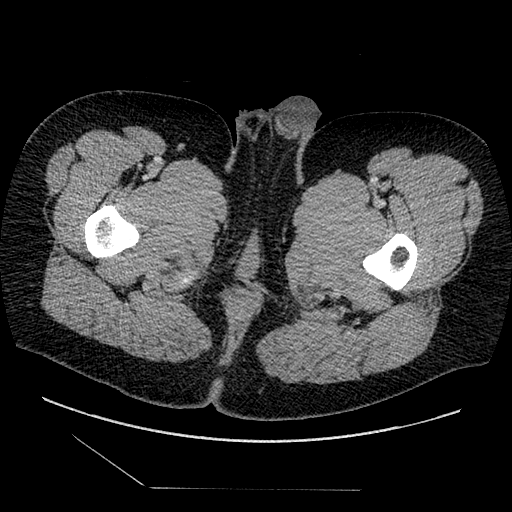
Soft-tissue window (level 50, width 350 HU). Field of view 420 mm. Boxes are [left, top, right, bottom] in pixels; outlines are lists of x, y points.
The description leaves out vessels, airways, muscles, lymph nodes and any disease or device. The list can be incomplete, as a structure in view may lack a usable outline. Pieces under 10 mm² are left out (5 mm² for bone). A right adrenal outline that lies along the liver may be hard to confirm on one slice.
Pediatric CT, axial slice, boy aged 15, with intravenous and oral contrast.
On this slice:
[{"structure": "gonad", "location": ["outline 294,96 303,96 310,98 316,104 318,111 317,117 311,127 305,131 298,133 290,133 284,130 278,124 273,114 273,109 279,103"], "area": "area 8.8 cm²"},
{"structure": "upper right femur", "location": ["outline 108,205 137,230 139,237 137,242 133,245 110,255 98,257 93,255 87,247 85,224 86,220 92,214"], "area": "area 13.2 cm²"},
{"structure": "upper left femur", "location": ["outline 396,234 403,234 408,237 415,245 417,254 413,272 407,283 400,289 395,289 365,269 362,265 366,256 380,250 384,244"], "area": "area 13.2 cm²"},
{"structure": "body surface (skin)", "location": ["outline 109,90 140,90 187,98 208,106 230,124 245,110 270,108 292,96 303,96 316,105 325,122 364,112 423,112 448,118 473,131 483,141 491,157 510,221 510,289 499,332 487,360 438,377 390,399 345,413 293,421 250,421 230,417 209,407 172,409 139,401 22,348 12,332 2,295 0,272 1,221 14,173 30,136 49,114 72,100"]}]